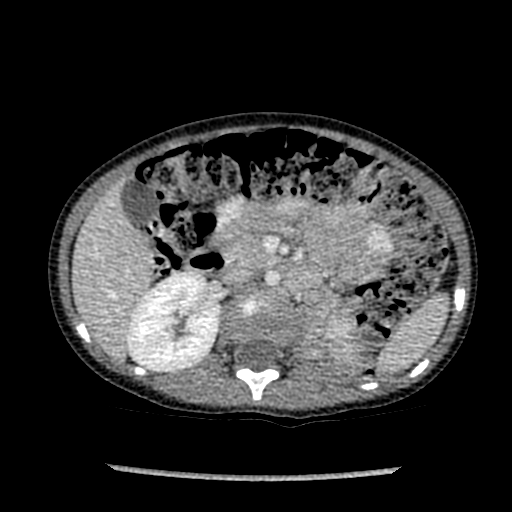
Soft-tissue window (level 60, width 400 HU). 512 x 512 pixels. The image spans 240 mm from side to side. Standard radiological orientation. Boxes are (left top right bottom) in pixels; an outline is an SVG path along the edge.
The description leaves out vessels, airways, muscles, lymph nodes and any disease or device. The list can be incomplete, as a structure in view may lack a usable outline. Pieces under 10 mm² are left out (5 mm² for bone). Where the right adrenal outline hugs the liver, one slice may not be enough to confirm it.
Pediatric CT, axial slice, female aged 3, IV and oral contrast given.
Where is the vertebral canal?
At (239 336 280 370).
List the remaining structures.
- Liver: outline M119 180H122L119 211L133 229L147 238L149 270L148 285L125 321V358L121 363L104 352L80 318L71 287L72 259L80 227L99 197Z
- Gallbladder: (120 177 156 225)
- Spleen: outline M440 295L446 297L447 312L441 331L434 343L417 359L390 371H385L381 364V355L390 340L410 317Z
- Pancreas: (228 233 279 270)
- Duodenum: (185 247 230 275)
- Small bowel: outline M231 198L263 205L294 198L321 208H361L376 217L390 233L395 247L379 273L331 285L350 321L354 374L348 382L325 383L294 367L293 358L302 332L305 309L287 288L282 265L296 264L306 258L307 248L302 237L283 230H256L238 233L226 244L211 242L220 224V206Z
- Large bowel: outline M277 125L302 127L333 136L392 162L422 187L445 228L449 243L447 269L434 290L382 346L377 355L378 371L369 379H363L358 370L353 314L338 294L341 284L382 276L399 249L388 222L369 207L360 204L323 205L295 196H282L264 203L231 195L217 204L216 228L207 241L186 252L179 269L161 278L154 275L151 240L144 227L155 217L159 199L153 188L134 176L137 163L156 152L193 140Z
- Right kidney: outline M181 272H194L204 278L207 291L218 304L217 332L209 351L194 365L168 371L145 368L132 358L128 350V322L136 305L150 288Z
- Bone: (77 323 89 341); (134 368 145 374); outline M245 368L256 373L262 372L267 369L275 370L278 373V376L275 379L268 382L262 389L261 396L259 399L255 400L253 398L252 391L248 384L239 378L236 374L240 369Z; (362 383 377 389); (410 360 428 376); (454 289 464 310)
- Body surface (skin): outline M244 113L320 116L372 132L432 168L463 206L477 256V288L471 320L451 360L436 377L412 395L382 407L302 419L179 411L146 401L108 382L81 360L65 338L50 299L48 256L54 227L70 195L100 165L143 140L191 122Z